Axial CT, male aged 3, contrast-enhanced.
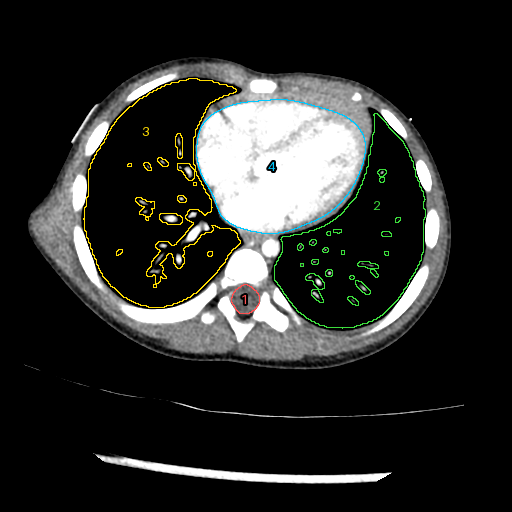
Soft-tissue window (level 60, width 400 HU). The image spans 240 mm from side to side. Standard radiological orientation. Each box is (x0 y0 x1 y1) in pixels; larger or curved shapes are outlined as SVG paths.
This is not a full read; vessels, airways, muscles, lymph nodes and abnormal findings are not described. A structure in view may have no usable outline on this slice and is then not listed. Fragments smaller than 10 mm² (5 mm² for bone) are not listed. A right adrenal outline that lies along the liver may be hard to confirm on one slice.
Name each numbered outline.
1: spinal canal
2: left lung
3: right lung
4: heart
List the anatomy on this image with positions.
| Structure | Location |
|---|---|
| Right lung | outline M188 78L212 80L236 89L208 105L193 138L196 174L211 199L212 207L205 215L197 209L187 212L185 217L193 224L176 244L159 241L155 245L160 251L146 274H154L156 283L160 276L165 278L159 264L168 253L172 254L173 262L179 268L184 262L183 248L193 244L201 234L210 232L213 229L211 225L234 230L240 243L196 293L172 305L148 307L123 297L110 286L96 264L83 219L88 195V169L111 126L129 106L165 84Z with a hole M178 133L182 138L180 158L175 145Z with a hole M178 163H188L194 170L191 180L177 168Z with a hole M137 197L154 202L149 216L139 213L144 207L135 200Z with a hole M161 213H175L182 221L168 224L159 218Z |
| Heart | outline M270 99L304 102L346 116L362 132L365 153L355 183L334 209L288 231L261 233L236 227L220 215L200 173L196 144L201 125L214 112L240 102Z |
| Thymus | outline M286 89L320 91L336 94L353 100L361 105L369 115V136L367 138L358 123L341 111L290 97L244 99L222 105L207 113V110L211 106L235 94L243 92L277 93Z |
| Spinal canal | (231 284 259 313) |
| Esophagus | (248 234 263 247) |
| Left lung | outline M374 113L403 141L413 161L425 199L423 252L407 286L382 315L354 327H326L296 310L274 280V265L282 251V236L323 226L339 215L356 196L368 165Z with a hole M310 273L322 280L323 288L319 289L312 280L305 278Z |
| Bones | (70 174 86 210); outline M76 226H78L83 233L93 260L97 277L102 288L98 287L88 277L79 260L73 239V231Z; (85 122 108 155); outline M213 283L216 285V292L214 296L193 317L178 322H140L127 315L121 309L120 304L143 309L172 308L195 298Z; outline M168 74H175V77L157 85L132 100L127 99V97L141 85Z; (201 313 214 323); outline M224 296H227L229 298L230 303L234 308L235 313L233 318L236 321L240 323L253 324L250 330L241 341H238L228 319L218 307L220 299Z; (221 248 267 287); (249 79 276 97); outline M264 292L268 294L270 303L288 319V326L283 331H278L265 321L256 320L253 317V313L259 305L260 298Z; outline M276 288L286 300L292 312L299 320V323L294 319V316L290 311L282 307L274 300L273 291Z; outline M424 266H427L428 268V275L420 292L411 304L392 322L376 331L368 333L392 311L406 291L415 275Z; (381 109 406 137); (416 160 432 191); (425 209 440 247) |
| Skin surface | outline M188 58H216L265 72H308L346 78L377 93L410 123L439 175L449 214L450 239L447 265L434 297L399 338L355 361L313 369L177 358L149 349L109 325L67 286L43 257L30 234V217L56 179L85 118L98 103L135 75L160 64Z |